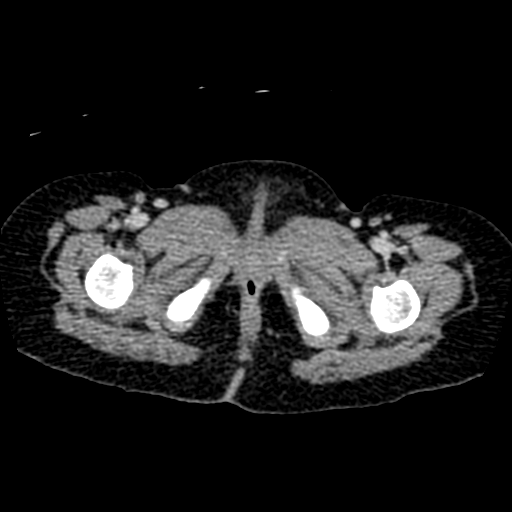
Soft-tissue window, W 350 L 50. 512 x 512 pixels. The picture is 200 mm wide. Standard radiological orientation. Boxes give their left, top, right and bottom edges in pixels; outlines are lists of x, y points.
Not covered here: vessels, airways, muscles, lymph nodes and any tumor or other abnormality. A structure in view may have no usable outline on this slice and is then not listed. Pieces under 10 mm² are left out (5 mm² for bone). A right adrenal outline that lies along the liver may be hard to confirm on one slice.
Transverse CT slice, girl, younger than 2 years, with intravenous and oral contrast.
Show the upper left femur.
At left=371, top=281, right=419, bottom=331.
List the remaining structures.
- Rectum: left=243, top=276, right=259, bottom=299
- Upper right femur: left=86, top=255, right=132, bottom=307
- Remaining bones: outline (203, 279) (208, 280) (209, 285) (192, 315) (189, 318) (182, 321) (174, 321) (170, 319) (167, 315) (167, 312) (169, 306) (175, 298) (196, 286); outline (295, 289) (298, 290) (298, 293) (301, 296) (310, 300) (323, 312) (328, 322) (328, 327) (325, 332) (319, 335) (314, 335) (307, 332) (304, 329) (300, 319) (298, 307) (296, 305) (296, 299) (293, 295) (293, 291)
- Body surface (skin): outline (245, 159) (274, 159) (301, 165) (321, 176) (339, 194) (353, 202) (396, 194) (455, 204) (480, 214) (510, 234) (511, 271) (506, 302) (510, 306) (483, 368) (458, 385) (380, 405) (302, 414) (266, 414) (229, 405) (185, 402) (111, 387) (48, 367) (22, 350) (1, 306) (5, 302) (0, 240) (1, 220) (25, 197) (48, 182) (73, 174) (124, 171) (154, 183) (168, 184) (210, 166)